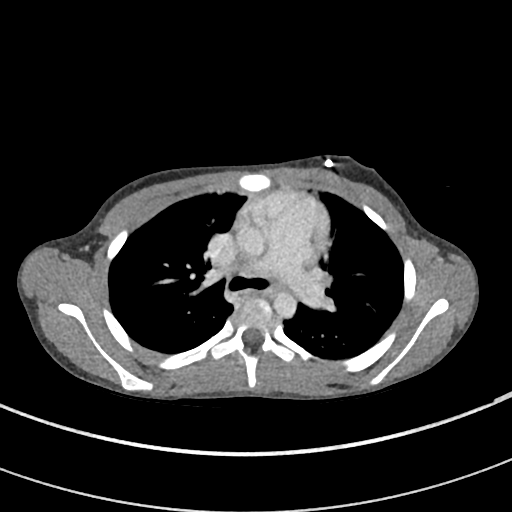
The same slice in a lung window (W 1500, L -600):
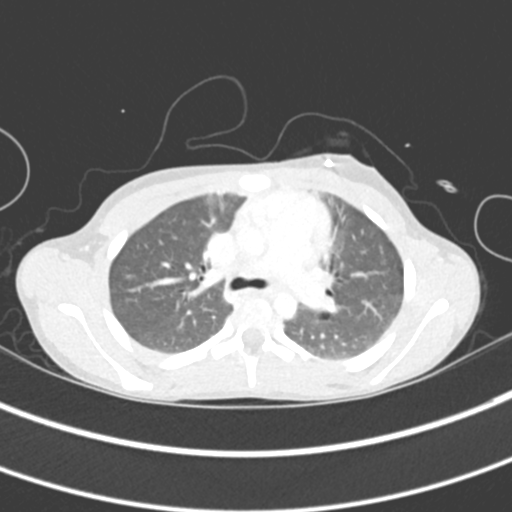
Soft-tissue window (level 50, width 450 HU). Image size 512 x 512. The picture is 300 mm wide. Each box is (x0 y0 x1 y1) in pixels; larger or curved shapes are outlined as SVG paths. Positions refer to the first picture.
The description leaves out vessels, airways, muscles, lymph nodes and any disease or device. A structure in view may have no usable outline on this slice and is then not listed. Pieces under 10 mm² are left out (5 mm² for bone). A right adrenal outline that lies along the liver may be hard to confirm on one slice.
Axial CT, male, 7 years old, with contrast.
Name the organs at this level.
Right lung, heart, spinal canal, esophagus and left lung.
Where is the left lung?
Outline M327 194L337 196L360 210L379 227L393 243L403 264V297L397 314L373 344L356 355L343 357L315 355L284 332V322L294 317L300 305L316 311L333 313L337 310L334 300L327 294L334 281L327 264L335 237L330 212L323 200Z.
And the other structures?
Right lung: outline M205 194H235L244 200L229 228L216 231L209 238L202 254L207 265L203 278L188 295L196 296L222 282L223 298L233 309L216 333L190 349L174 353L151 349L132 338L112 310L108 286L110 265L130 235L160 212L177 202Z with a hole M166 277H173L176 281L156 283Z; (230 277 259 289)
Heart: outline M280 191H299L316 198L327 211L329 232L320 255L309 265L290 273H262L247 266L239 257L233 240L234 226L246 206Z
Spinal canal: (242 329 262 347)
Esophagus: (262 287 276 297)
Bones: outline M61 303H67L77 306L81 310L86 325L92 337L98 345L126 371L138 379L150 383L152 385L151 388L126 389L122 385L120 376L117 371L96 347L81 322L77 318L65 314L58 308V306Z; outline M104 310L108 311L113 316L125 332L131 347L130 351L122 346L113 336L106 323L104 317Z; (108 231 127 258); outline M228 320L231 324L232 331L218 343L227 342L236 334L240 326H246L241 334L243 344L242 351L246 355L256 358L257 360L255 365V384L252 387L248 382L245 360L237 349L221 357L215 358L212 355V349L210 348L204 357L178 368L167 369L160 366V364L171 356L196 348L210 339L224 327Z; (240 174 269 191); (260 301 270 314); outline M278 325L281 326L283 333L290 340L301 347L310 356L304 359L295 351L293 353L292 358L289 361H286L270 349L265 351L262 348V345L265 340L266 331L276 345L285 348L286 347L274 336V331Z; outline M391 334H394V338L390 346L374 362L363 369L357 371H350L347 369V366L344 363L346 361L367 351Z; (364 206 386 228); outline M442 298L446 300L448 303L447 309L444 312L434 316L423 327L413 344L403 356L377 383H372L371 381L401 353L409 343L430 308L435 302Z; (404 260 416 299)
Skin surface: outline M317 155L344 156L373 170L425 228L456 246L470 260L478 286L475 313L458 342L431 368L377 393L352 399L230 398L158 402L116 395L79 379L43 347L18 292L20 266L36 247L84 227L120 188L163 170L265 164Z